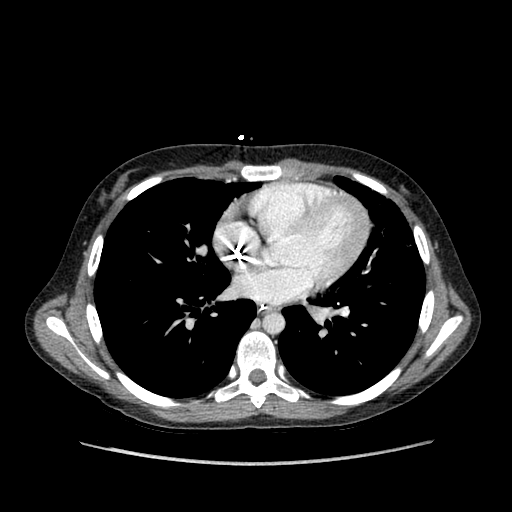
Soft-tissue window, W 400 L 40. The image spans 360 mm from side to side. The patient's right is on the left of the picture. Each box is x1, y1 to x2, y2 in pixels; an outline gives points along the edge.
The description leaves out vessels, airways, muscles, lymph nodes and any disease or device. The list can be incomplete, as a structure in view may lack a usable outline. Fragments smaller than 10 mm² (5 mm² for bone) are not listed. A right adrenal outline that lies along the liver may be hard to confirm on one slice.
Axial CT image, 13-year-old female, IV and oral contrast given.
Outlined structures:
- Spinal canal: x1=249 y1=369 x2=265 y2=384
- Right lung: outline [177, 178, 215, 180, 225, 184, 256, 182, 259, 185, 235, 196, 217, 220, 210, 242, 194, 249, 195, 257, 204, 257, 211, 248, 230, 275, 229, 283, 212, 303, 251, 300, 255, 305, 255, 316, 239, 339, 223, 379, 210, 389, 187, 397, 155, 393, 123, 371, 108, 349, 94, 300, 94, 282, 110, 225, 130, 201, 158, 184] with a hole [187, 311, 196, 319, 194, 327, 188, 330, 182, 322, 171, 329, 172, 322]; 123.2 cm²
- Left lung: outline [337, 176, 390, 200, 402, 214, 423, 266, 425, 290, 413, 339, 399, 360, 368, 387, 353, 393, 331, 395, 307, 387, 291, 374, 280, 354, 278, 340, 286, 327, 282, 311, 290, 306, 303, 307, 319, 326, 317, 335, 320, 339, 328, 334, 327, 321, 331, 322, 337, 316, 348, 319, 350, 316, 350, 307, 339, 301, 334, 305, 319, 305, 315, 301, 338, 292, 346, 274, 367, 247, 376, 224, 368, 208, 337, 184] with a hole [375, 247, 379, 249, 372, 261, 372, 269, 364, 276, 361, 269]; 78.5 cm²
- Heart: outline [287, 179, 320, 180, 346, 191, 365, 209, 369, 233, 356, 260, 331, 284, 299, 299, 270, 300, 255, 295, 235, 278, 218, 257, 212, 240, 218, 220, 232, 202, 256, 188]; 71.7 cm²
- Esophagus: x1=257 y1=302 x2=270 y2=314
- Right breast: outline [141, 156, 157, 156, 163, 160, 164, 165, 161, 169, 126, 187, 102, 212, 90, 215, 87, 212, 88, 204, 93, 193, 102, 181, 118, 167]; 9.0 cm²
- Left breast: outline [385, 169, 390, 169, 401, 174, 415, 185, 422, 198, 422, 206, 419, 209, 416, 208, 402, 193, 381, 177, 380, 173]; 3.6 cm²
- Bones: outline [49, 317, 55, 317, 63, 322, 70, 337, 80, 352, 95, 366, 104, 371, 108, 375, 107, 378, 102, 377, 95, 371, 85, 361, 67, 338, 56, 333, 48, 327, 46, 320]; x1=86 y1=305 x2=101 y2=341; outline [98, 237, 101, 237, 102, 239, 99, 261, 93, 273, 89, 274, 87, 270, 87, 265, 93, 244]; outline [118, 374, 122, 374, 145, 390, 166, 398, 174, 404, 171, 406, 158, 406, 141, 400, 126, 388, 120, 381]; outline [151, 178, 159, 178, 160, 180, 131, 199, 128, 198, 127, 195, 134, 187]; outline [254, 331, 266, 335, 273, 346, 275, 357, 274, 375, 294, 389, 304, 390, 309, 394, 309, 397, 306, 399, 300, 396, 295, 401, 290, 401, 270, 392, 265, 395, 265, 399, 259, 407, 253, 404, 250, 400, 251, 397, 246, 393, 239, 393, 224, 401, 216, 400, 215, 394, 219, 388, 231, 384, 240, 377, 240, 368, 237, 361, 238, 348, 243, 337] with a hole [257, 367, 265, 372, 267, 380, 256, 387, 248, 381, 248, 374]; x1=230 y1=366 x2=235 y2=376; x1=242 y1=166 x2=281 y2=180; x1=279 y1=366 x2=283 y2=378; outline [395, 370, 398, 370, 399, 372, 397, 377, 389, 386, 375, 397, 357, 404, 338, 404, 335, 402, 343, 397, 352, 396, 363, 392]; outline [355, 174, 365, 176, 381, 184, 385, 188, 385, 192, 380, 192, 361, 182, 354, 176]; outline [416, 227, 418, 227, 423, 232, 426, 240, 429, 252, 429, 260, 427, 262, 424, 261, 420, 255, 415, 240, 414, 229]; x1=419 y1=292 x2=434 y2=331; outline [458, 316, 461, 317, 461, 320, 453, 331, 430, 355, 427, 355, 426, 352, 437, 337, 444, 323, 447, 320]
- Skin surface: outline [234, 143, 344, 146, 381, 158, 408, 175, 439, 214, 477, 299, 479, 329, 461, 359, 414, 398, 375, 417, 335, 427, 275, 429, 167, 429, 149, 425, 107, 406, 41, 359, 26, 336, 26, 314, 58, 266, 74, 224, 98, 184, 123, 163, 152, 150, 183, 144]